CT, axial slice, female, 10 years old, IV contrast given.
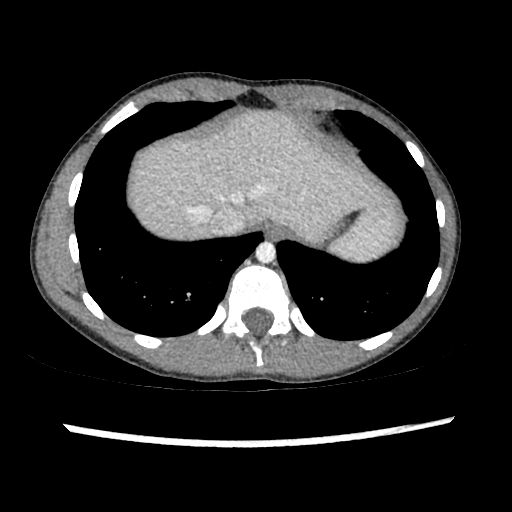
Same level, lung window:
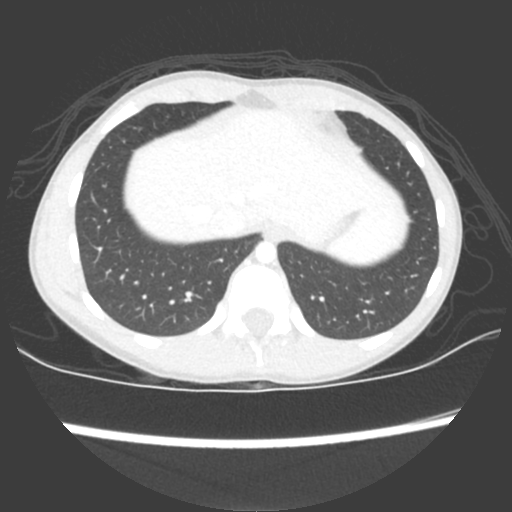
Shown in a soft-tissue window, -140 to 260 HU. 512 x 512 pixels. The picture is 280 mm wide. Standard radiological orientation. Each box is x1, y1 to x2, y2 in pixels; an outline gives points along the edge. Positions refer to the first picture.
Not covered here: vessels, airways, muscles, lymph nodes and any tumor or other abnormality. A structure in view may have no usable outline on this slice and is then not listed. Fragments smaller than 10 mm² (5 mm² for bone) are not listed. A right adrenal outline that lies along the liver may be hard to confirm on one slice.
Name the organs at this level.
Right lung, liver, vertebral canal, esophagus, left lung and spleen.
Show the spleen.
Outline [377, 205, 396, 206, 404, 214, 403, 232, 398, 244, 393, 249, 363, 262, 347, 261, 327, 251, 326, 248, 355, 221, 365, 208].
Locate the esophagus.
At x1=265 y1=224 x2=287 y2=241.
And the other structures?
- Right lung: outline [226, 101, 229, 106, 135, 149, 125, 174, 123, 201, 135, 223, 148, 236, 162, 242, 190, 244, 256, 233, 261, 235, 261, 239, 232, 271, 223, 296, 204, 323, 178, 335, 149, 335, 129, 329, 115, 321, 86, 286, 75, 217, 84, 171, 100, 141, 121, 122, 151, 104, 215, 104]
- Liver: outline [248, 110, 280, 112, 332, 142, 383, 184, 397, 203, 373, 204, 347, 211, 333, 232, 316, 243, 306, 240, 276, 219, 258, 221, 236, 233, 197, 239, 170, 239, 145, 226, 135, 214, 127, 193, 136, 155, 156, 142, 213, 132, 238, 113]
- Vertebral canal: x1=242 y1=307 x2=273 y2=335
- Left lung: outline [339, 110, 358, 112, 370, 118, 405, 147, 421, 169, 431, 191, 439, 235, 437, 264, 413, 310, 390, 329, 356, 339, 327, 337, 310, 326, 290, 290, 278, 260, 277, 248, 281, 242, 294, 242, 350, 266, 371, 266, 399, 250, 406, 239, 410, 217, 402, 198, 366, 162, 361, 155, 362, 149, 349, 137, 345, 125, 338, 118, 336, 112]
- Bone: x1=68 y1=173 x2=81 y2=205; x1=68 y1=234 x2=78 y2=262; x1=83 y1=293 x2=103 y2=318; outline [130, 102, 133, 103, 134, 107, 137, 110, 105, 132, 103, 132, 102, 129, 105, 124]; x1=134 y1=335 x2=161 y2=348; outline [220, 305, 225, 310, 225, 318, 209, 332, 202, 335, 199, 334, 199, 329, 213, 317]; outline [256, 265, 272, 270, 278, 275, 287, 296, 288, 310, 291, 312, 294, 308, 298, 309, 313, 332, 311, 336, 302, 333, 289, 316, 289, 330, 284, 334, 272, 335, 268, 331, 272, 326, 274, 315, 268, 309, 259, 306, 250, 307, 241, 314, 241, 320, 248, 330, 242, 336, 234, 332, 227, 334, 223, 330, 228, 318, 228, 299, 235, 276, 244, 268]; x1=250 y1=342 x2=263 y2=366; x1=360 y1=332 x2=391 y2=350; x1=406 y1=142 x2=423 y2=166; x1=426 y1=268 x2=441 y2=295; x1=436 y1=200 x2=445 y2=226
- Body surface (skin): outline [191, 71, 252, 80, 301, 78, 344, 86, 386, 110, 429, 154, 455, 198, 460, 226, 459, 249, 451, 280, 440, 304, 426, 324, 403, 346, 357, 373, 328, 381, 198, 383, 155, 375, 116, 357, 76, 331, 46, 302, 32, 274, 30, 242, 38, 208, 60, 162, 78, 139, 126, 94, 157, 78]